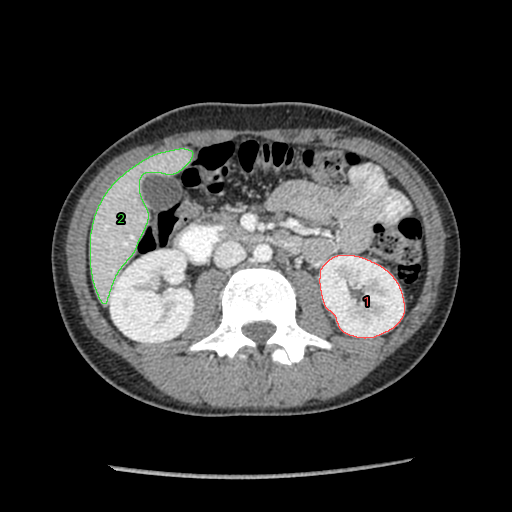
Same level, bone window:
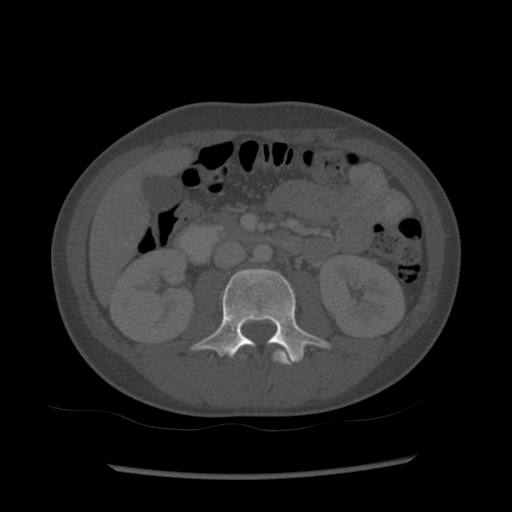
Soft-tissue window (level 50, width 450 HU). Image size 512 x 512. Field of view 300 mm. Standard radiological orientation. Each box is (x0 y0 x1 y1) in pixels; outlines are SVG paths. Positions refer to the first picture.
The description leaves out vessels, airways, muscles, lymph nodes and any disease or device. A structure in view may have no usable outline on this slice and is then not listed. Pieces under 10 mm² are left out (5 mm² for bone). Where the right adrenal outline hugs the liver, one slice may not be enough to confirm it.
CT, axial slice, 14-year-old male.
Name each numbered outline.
1: left kidney
2: liver
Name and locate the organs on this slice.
The liver is at outline M179 148L193 153L181 170L173 174L146 172L139 180V192L148 212L147 223L134 252L115 276L106 303H102L94 287L90 268V233L98 205L111 185L130 168L149 156Z. The right kidney is at outline M163 248L178 249L186 257L183 272L170 279L168 287L189 290L193 298V312L186 328L173 339L142 342L124 335L116 327L109 312L110 298L118 278L134 260Z. The large intestine is at outline M185 195H188L201 208L200 213L184 224L167 245L154 247L138 253V247L152 218L154 216L164 214L177 206L183 200Z; outline M248 138L279 140L298 148L347 150L357 155L360 161L346 169V180L340 184L323 183L294 170L276 173L271 168L257 167L249 174L234 159L220 192L208 191L200 185L183 186L180 175L192 163L200 146L220 140L239 142Z; outline M408 215L418 217L423 225L421 243L422 272L419 281L410 287L406 286L399 279L393 262L369 246L372 228L376 222L392 228L399 220Z. Gallbladder at (140 173 182 213). The duodenum is at outline M194 222L208 225H224L245 234L297 235L302 239L304 245L302 251L296 253L269 242L247 243L229 239L218 243L213 248L210 259L206 264L196 265L189 261L187 254L182 248L172 245L178 234L188 224Z. Small intestine at outline M363 163L378 164L388 184L411 202L412 210L390 225L375 219L362 251H338L317 265L308 263L303 258L308 240L315 237L335 240L342 223L338 219L325 224L315 223L287 211H268L263 206L266 198L276 186L291 179L329 187L345 185L348 183V171Z. Left kidney: outline M337 255L365 258L380 265L393 276L404 302L403 316L393 328L365 338L349 335L339 328L335 316L324 305L319 283L320 269Z. Skeleton at outline M249 268H265L282 275L295 294L294 316L297 325L329 343L330 347L306 344L299 361L283 364L272 356L275 350L283 348L267 342L276 331V326L269 320H254L241 326L242 333L254 344L240 347L232 357L227 353L221 356L213 349H190L219 327L222 318L221 293L230 287L239 273L244 274Z. The outer skin contour is at outline M201 102H305L334 108L396 138L436 178L451 206L459 235L457 286L439 335L417 364L397 381L369 397L327 411L301 415L211 417L176 413L139 401L108 383L80 354L62 320L52 276V240L62 205L87 167L121 137L169 110Z.